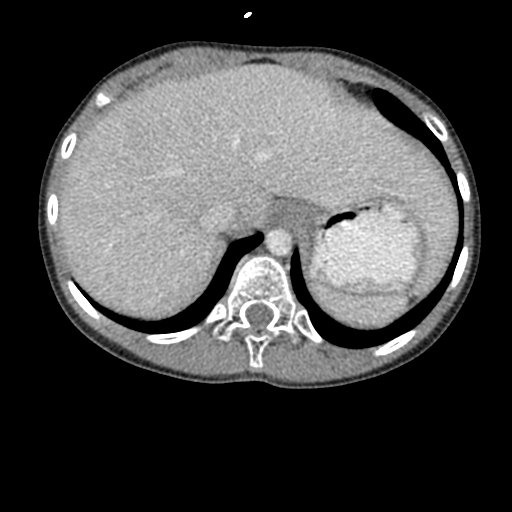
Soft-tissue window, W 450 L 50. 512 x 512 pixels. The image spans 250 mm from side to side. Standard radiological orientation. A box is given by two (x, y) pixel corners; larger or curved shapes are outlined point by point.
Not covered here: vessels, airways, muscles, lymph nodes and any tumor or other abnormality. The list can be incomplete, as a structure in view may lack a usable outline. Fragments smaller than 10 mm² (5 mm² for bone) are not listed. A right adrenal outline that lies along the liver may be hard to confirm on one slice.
CT, axial slice, 7-year-old female, IV and oral contrast given.
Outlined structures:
- Liver: outline (242, 65) (290, 68) (333, 82) (371, 105) (436, 159) (455, 194) (458, 226) (449, 259) (422, 298) (415, 297) (413, 290) (426, 256) (424, 228) (411, 205) (391, 194) (339, 208) (321, 207) (292, 195) (276, 195) (259, 224) (248, 231) (225, 236) (219, 259) (204, 286) (186, 305) (168, 315) (138, 317) (124, 313) (96, 299) (79, 283) (62, 248) (60, 205) (66, 174) (91, 122) (131, 89) (149, 80) (200, 69)
- Right lung: outline (257, 232) (263, 236) (261, 243) (239, 260) (225, 293) (205, 318) (196, 325) (169, 333) (144, 333) (110, 319) (95, 306) (97, 304) (118, 314) (142, 320) (160, 320) (172, 316) (191, 304) (204, 291) (232, 241)
- Spinal canal: outline (260, 303) (265, 304) (271, 310) (272, 315) (269, 322) (266, 325) (262, 327) (257, 327) (249, 322) (246, 315) (246, 310) (251, 305)
- Stomach: outline (381, 198) (405, 202) (419, 226) (422, 254) (412, 281) (403, 287) (356, 288) (311, 276) (298, 241) (283, 220) (283, 209) (292, 202) (299, 202) (313, 210) (337, 212)
- Left lung: outline (458, 245) (460, 248) (451, 279) (435, 305) (415, 326) (377, 345) (361, 348) (343, 347) (322, 337) (314, 327) (307, 309) (297, 298) (292, 286) (290, 268) (292, 256) (296, 253) (299, 257) (305, 287) (313, 301) (325, 314) (348, 328) (366, 331) (378, 330) (403, 316) (431, 293) (445, 275); outline (376, 88) (384, 90) (398, 99) (440, 142) (449, 166) (454, 174) (454, 181) (437, 157) (421, 140) (396, 125) (378, 109) (372, 98) (372, 92)
- Spleen: outline (312, 280) (350, 295) (402, 292) (407, 298) (407, 305) (393, 321) (380, 327) (367, 329) (350, 327) (331, 316) (320, 306) (310, 288)
- Bones: (47, 194)-(58, 224); (61, 134)-(76, 158); outline (68, 282) (71, 282) (76, 287) (95, 310) (98, 315) (97, 318) (91, 316) (86, 312) (76, 301) (69, 289); (96, 93)-(109, 105); (148, 329)-(195, 344); (208, 304)-(225, 321); outline (265, 256) (273, 259) (283, 269) (295, 304) (293, 314) (301, 310) (306, 312) (313, 329) (320, 337) (318, 342) (304, 334) (293, 317) (290, 319) (292, 335) (296, 339) (294, 344) (284, 337) (282, 331) (275, 333) (269, 330) (267, 326) (274, 314) (273, 310) (262, 301) (256, 301) (246, 308) (248, 327) (241, 327) (231, 332) (227, 340) (216, 335) (216, 327) (228, 318) (228, 298) (239, 271) (253, 258); outline (249, 334) (263, 334) (266, 337) (266, 344) (261, 352) (262, 365) (260, 367) (254, 367) (250, 364) (251, 356) (246, 341) (246, 337); (375, 331)-(414, 355); (379, 433)-(394, 447); (424, 110)-(447, 140); (451, 247)-(467, 287); (458, 173)-(469, 200)
- Skin surface: outline (197, 40) (267, 46) (318, 46) (350, 52) (384, 67) (416, 87) (446, 117) (466, 154) (475, 183) (479, 208) (479, 255) (473, 281) (459, 310) (441, 335) (419, 355) (380, 375) (332, 387) (287, 388) (258, 382) (202, 383) (132, 365) (95, 344) (66, 315) (48, 278) (38, 232) (40, 185) (52, 145) (78, 104) (109, 72) (153, 48); (378, 432)-(395, 448)